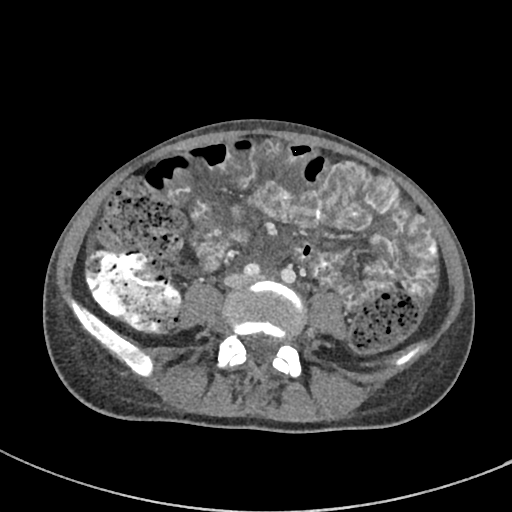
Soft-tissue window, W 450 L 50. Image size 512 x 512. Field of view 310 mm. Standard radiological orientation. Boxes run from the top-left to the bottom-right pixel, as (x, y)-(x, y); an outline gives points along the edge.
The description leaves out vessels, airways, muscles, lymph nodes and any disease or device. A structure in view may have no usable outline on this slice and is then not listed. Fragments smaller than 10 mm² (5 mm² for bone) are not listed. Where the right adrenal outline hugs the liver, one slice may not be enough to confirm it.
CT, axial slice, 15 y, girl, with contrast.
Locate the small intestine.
Outline (269, 136) (315, 146) (332, 163) (347, 160) (376, 168) (392, 178) (409, 200) (421, 206) (435, 235) (439, 260) (437, 287) (428, 306) (410, 291) (391, 287) (375, 293) (355, 311) (346, 311) (336, 293) (312, 284) (308, 271) (294, 260) (293, 251) (303, 241) (327, 251) (354, 244) (344, 272) (351, 282) (357, 284) (362, 263) (372, 257) (368, 234) (329, 227) (301, 228) (266, 216) (257, 219) (243, 248) (232, 246) (226, 250) (223, 262) (216, 270) (190, 278) (175, 273) (188, 244) (187, 234) (192, 218) (180, 207) (151, 192) (145, 179) (149, 167) (166, 155) (193, 146) (235, 137) (260, 142).
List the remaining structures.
Large intestine: outline (134, 172) (142, 174) (147, 190) (155, 198) (179, 209) (190, 220) (184, 234) (185, 244) (171, 275) (171, 281) (181, 295) (182, 313) (176, 327) (166, 334) (140, 332) (107, 312) (93, 298) (85, 278) (85, 252) (92, 226) (113, 191); outline (393, 289) (403, 290) (421, 303) (424, 313) (420, 322) (410, 334) (387, 349) (369, 354) (356, 352) (348, 342) (350, 327) (355, 316) (373, 297)
Bones: outline (72, 303) (76, 304) (81, 310) (84, 310) (95, 317) (121, 338) (134, 346) (140, 353) (147, 356) (151, 362) (150, 372) (147, 375) (138, 373) (119, 354) (91, 333) (80, 321) (74, 311); (218, 335)-(245, 366); (234, 322)-(284, 337); outline (260, 281) (273, 281) (287, 287) (298, 297) (301, 304) (301, 308) (297, 308) (291, 300) (271, 290) (255, 292) (250, 289) (251, 286); (272, 345)-(300, 376); outline (416, 349) (417, 350) (406, 361) (399, 364) (397, 363) (397, 361) (403, 356) (407, 355)
Skin surface: outline (239, 119) (293, 122) (349, 140) (412, 180) (449, 223) (471, 275) (475, 302) (473, 337) (456, 380) (445, 395) (422, 414) (390, 427) (312, 433) (135, 421) (111, 417) (88, 407) (60, 379) (46, 347) (42, 301) (50, 257) (69, 221) (85, 200) (130, 160) (190, 130)